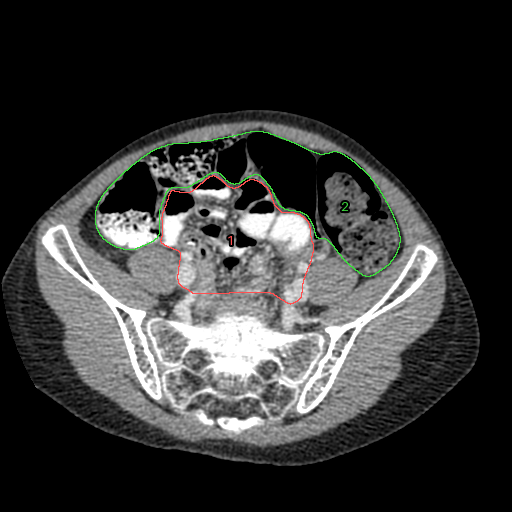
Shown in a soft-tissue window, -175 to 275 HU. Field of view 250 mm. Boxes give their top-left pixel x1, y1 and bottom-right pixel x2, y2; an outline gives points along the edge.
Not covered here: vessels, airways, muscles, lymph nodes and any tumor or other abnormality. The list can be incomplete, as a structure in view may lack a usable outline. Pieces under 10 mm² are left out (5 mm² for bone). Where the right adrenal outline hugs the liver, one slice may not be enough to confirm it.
Axial CT image, female aged 7, with intravenous and oral contrast.
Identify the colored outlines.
1: small intestine
2: large intestine
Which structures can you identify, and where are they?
- Large intestine: outline [250, 131, 268, 132, 320, 154, 337, 151, 362, 168, 379, 188, 397, 224, 400, 242, 390, 263, 370, 276, 359, 273, 326, 239, 316, 237, 305, 214, 281, 207, 270, 187, 257, 174, 233, 184, 213, 172, 188, 187, 170, 188, 159, 210, 157, 238, 135, 249, 116, 247, 99, 234, 95, 224, 98, 201, 107, 188, 141, 157, 167, 144, 212, 140]
- Small intestine: outline [212, 175, 233, 188, 249, 179, 257, 180, 267, 187, 274, 204, 282, 212, 300, 214, 308, 221, 313, 252, 301, 297, 297, 301, 290, 304, 269, 292, 192, 293, 178, 283, 180, 253, 160, 241, 162, 212, 171, 190, 189, 192]
- Bones: outline [58, 225, 65, 227, 77, 253, 95, 280, 124, 305, 143, 311, 141, 328, 147, 348, 156, 364, 157, 378, 161, 388, 157, 396, 149, 393, 138, 379, 122, 332, 110, 307, 99, 294, 61, 265, 44, 245, 42, 241, 44, 235]; outline [220, 314, 250, 316, 270, 335, 298, 336, 315, 332, 322, 337, 321, 352, 313, 360, 310, 373, 297, 385, 295, 397, 281, 414, 273, 416, 268, 413, 255, 395, 225, 401, 205, 393, 194, 403, 178, 405, 166, 393, 163, 366, 147, 324, 160, 318, 200, 327] with a hole [195, 347, 205, 348, 211, 360, 190, 371, 181, 360, 188, 350] with a hole [264, 359, 272, 359, 279, 365, 269, 380, 255, 371, 257, 364]; x1=194 y1=410 x2=213 y2=424; x1=219 y1=418 x2=259 y2=431; outline [419, 245, 429, 248, 436, 256, 436, 261, 424, 280, 411, 294, 371, 319, 360, 329, 323, 398, 311, 409, 300, 412, 297, 408, 298, 398, 310, 382, 329, 347, 330, 337, 327, 328, 347, 324, 376, 304, 399, 277, 410, 255]
- Skin surface: outline [238, 110, 274, 110, 312, 118, 343, 133, 387, 168, 414, 196, 439, 231, 467, 289, 477, 319, 477, 356, 467, 374, 448, 393, 418, 418, 390, 435, 317, 463, 278, 466, 224, 460, 151, 447, 86, 423, 51, 399, 35, 383, 19, 351, 1, 300, 1, 274, 30, 227, 85, 175, 124, 147, 160, 128, 197, 116]